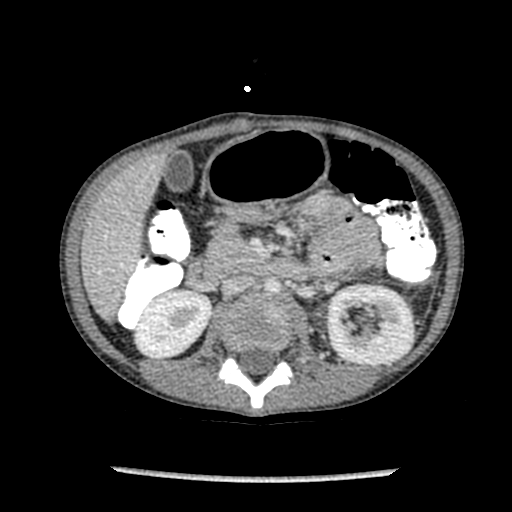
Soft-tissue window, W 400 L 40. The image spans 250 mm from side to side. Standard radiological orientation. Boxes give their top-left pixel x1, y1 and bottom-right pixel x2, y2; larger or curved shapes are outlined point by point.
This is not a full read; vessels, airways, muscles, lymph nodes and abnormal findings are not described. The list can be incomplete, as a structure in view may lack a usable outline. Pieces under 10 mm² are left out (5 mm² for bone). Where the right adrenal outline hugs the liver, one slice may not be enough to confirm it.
Pediatric CT, axial slice, male, 6 years old, IV and oral contrast given.
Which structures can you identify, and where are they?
The liver is at outline [163, 150, 167, 154, 143, 216, 139, 258, 111, 317, 104, 320, 90, 300, 83, 277, 82, 237, 86, 221, 99, 195, 116, 174, 137, 160]. Gallbladder at outline [182, 150, 189, 152, 191, 154, 193, 169, 192, 178, 189, 185, 185, 189, 180, 190, 173, 187, 166, 180, 164, 177, 164, 169, 171, 155, 176, 151]. Stomach: outline [267, 128, 295, 128, 320, 138, 327, 157, 327, 167, 320, 184, 303, 197, 268, 206, 249, 207, 215, 201, 205, 183, 205, 168, 209, 160, 230, 143]. Pancreas: outline [225, 235, 234, 235, 243, 240, 247, 244, 251, 254, 249, 256, 243, 256, 235, 259, 223, 259, 211, 254, 209, 250, 211, 242, 214, 239]. Duodenum at outline [198, 257, 206, 257, 222, 264, 262, 263, 273, 259, 283, 259, 314, 260, 327, 265, 351, 264, 354, 267, 349, 276, 287, 278, 278, 275, 236, 274, 226, 277, 210, 288, 205, 288, 194, 285, 186, 278, 188, 263]. Small intestine: outline [320, 194, 338, 196, 371, 219, 377, 230, 382, 252, 379, 264, 366, 267, 350, 262, 334, 263, 310, 257, 308, 251, 318, 234, 318, 227, 307, 215, 284, 214, 255, 221, 235, 218, 236, 211, 240, 208, 282, 208]. Large intestine at outline [159, 194, 166, 194, 178, 203, 191, 236, 192, 250, 182, 266, 181, 283, 151, 298, 134, 327, 127, 329, 119, 323, 116, 315, 128, 282, 144, 254, 146, 220, 152, 201]; outline [326, 135, 378, 146, 403, 165, 415, 188, 436, 249, 433, 270, 426, 280, 404, 282, 390, 276, 378, 224, 327, 181, 329, 157, 324, 139]. The right kidney is at outline [173, 291, 195, 292, 207, 298, 211, 308, 209, 319, 199, 335, 183, 351, 165, 357, 149, 357, 140, 351, 135, 343, 138, 322, 152, 300]. The left kidney is at outline [353, 285, 387, 286, 399, 291, 405, 298, 412, 320, 413, 343, 401, 358, 386, 363, 355, 363, 341, 358, 330, 345, 327, 323, 334, 294]. Bones at outline [229, 359, 232, 359, 235, 362, 241, 373, 255, 387, 260, 385, 273, 373, 277, 366, 283, 362, 288, 366, 291, 372, 291, 375, 288, 377, 290, 381, 287, 384, 274, 386, 263, 396, 261, 406, 258, 408, 253, 407, 251, 404, 250, 395, 246, 391, 235, 384, 227, 384, 219, 376, 222, 366]. The skin surface is at outline [228, 112, 311, 116, 356, 126, 418, 156, 441, 179, 451, 195, 461, 221, 464, 249, 463, 275, 455, 310, 431, 352, 410, 373, 382, 393, 342, 409, 271, 417, 245, 417, 187, 407, 147, 393, 117, 375, 94, 354, 74, 326, 62, 293, 58, 259, 64, 221, 84, 181, 105, 160, 127, 146].